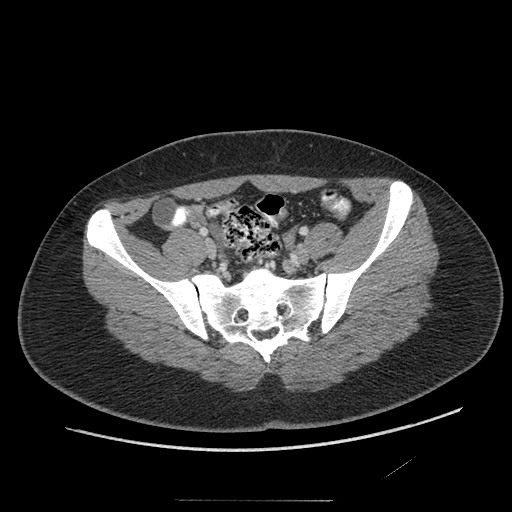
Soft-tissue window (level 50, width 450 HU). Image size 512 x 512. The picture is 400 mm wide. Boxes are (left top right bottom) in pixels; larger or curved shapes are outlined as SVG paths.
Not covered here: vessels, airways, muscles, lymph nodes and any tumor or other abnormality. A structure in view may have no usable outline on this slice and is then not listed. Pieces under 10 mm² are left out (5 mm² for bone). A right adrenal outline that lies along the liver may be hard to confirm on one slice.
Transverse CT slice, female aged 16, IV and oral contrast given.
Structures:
| Structure | Location |
|---|---|
| Small intestine | outline M180 206H183L186 212L180 224L175 226L173 222L176 217L178 208Z |
| Large intestine | outline M271 192L280 194L287 200L285 218L273 230L281 242V251L277 257H263L248 263L243 262L239 259L236 248L224 242L221 218L218 216L210 218L206 210L213 204L227 199L253 204Z; (320 188 350 219) |
| Gonads (ovaries) | (153 198 176 226); (185 205 206 224); (208 222 221 243) |
| Skeleton | outline M398 181L408 186L412 195L404 223L388 246L357 278L343 313L324 333L321 327L322 308L306 327L308 339L289 337L286 343L272 351L269 361L248 343L227 340L210 324L203 310L201 316L207 338L194 333L185 326L162 293L140 275L90 244L87 238L90 218L99 210H107L130 258L151 277L167 282L182 279L190 282L196 275L208 274L217 277L225 287H231L257 269H265L288 280L313 278L324 273L327 276L329 273H346L357 269L378 243L389 205L390 186Z with a hole M326 280L328 284L326 286V302L324 303L323 286Z with a hole M279 303H285L291 309L287 316L291 319L286 323L277 314Z with a hole M241 307L248 311V318L236 323L233 319Z with a hole M273 326L280 331L270 340L259 341L252 335L254 329L264 330Z |
| Outer skin contour | outline M265 129L318 132L376 148L429 177L458 203L487 240L497 262L503 288L501 318L484 355L453 381L403 407L353 423L300 431L272 429L240 435H208L161 429L100 413L51 387L32 368L24 354L18 334V305L34 256L66 204L100 176L165 144L200 134Z |